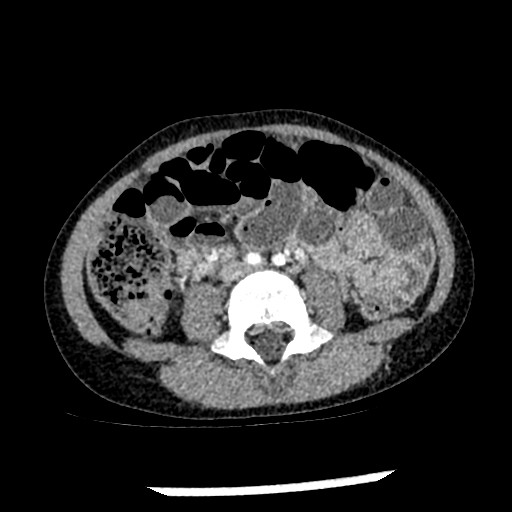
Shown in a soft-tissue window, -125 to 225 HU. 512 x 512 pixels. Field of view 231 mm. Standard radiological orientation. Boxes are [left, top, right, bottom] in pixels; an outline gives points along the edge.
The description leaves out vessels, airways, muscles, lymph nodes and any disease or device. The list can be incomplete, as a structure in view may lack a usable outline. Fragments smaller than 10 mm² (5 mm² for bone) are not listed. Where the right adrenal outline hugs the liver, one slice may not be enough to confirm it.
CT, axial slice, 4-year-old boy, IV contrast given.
On this slice:
Large bowel: outline 129,187 140,189 172,263 171,306 162,334 154,338 130,333 108,317 92,297 84,269 84,253 93,232 119,194; outline 306,140 335,142 353,149 360,155 362,162 355,170 352,179 355,197 344,210 330,207 321,200 312,187 302,182 297,150; [360, 296, 389, 321]
Small bowel: outline 242,129 269,132 292,146 299,181 311,188 326,207 336,212 346,211 356,199 354,177 365,158 399,182 405,190 406,203 425,216 436,249 435,265 421,296 393,314 381,295 361,295 354,288 341,288 332,271 319,267 302,248 290,243 267,250 246,250 233,239 224,239 175,254 144,196 142,185 146,177 160,161
Bone: outline 267,270 286,276 293,283 305,306 309,325 321,326 331,336 308,352 293,353 283,359 295,330 285,321 273,320 269,323 252,323 243,333 244,341 262,363 244,357 232,359 214,351 212,346 217,346 217,340 220,341 221,338 227,341 229,338 231,325 228,308 232,291 250,274
Body surface (skin): outline 269,109 304,110 341,122 397,153 439,190 465,231 473,259 471,300 457,334 432,362 397,385 352,403 310,413 192,421 146,413 101,397 70,369 56,345 46,315 44,276 60,229 96,182 132,149 159,130 199,116